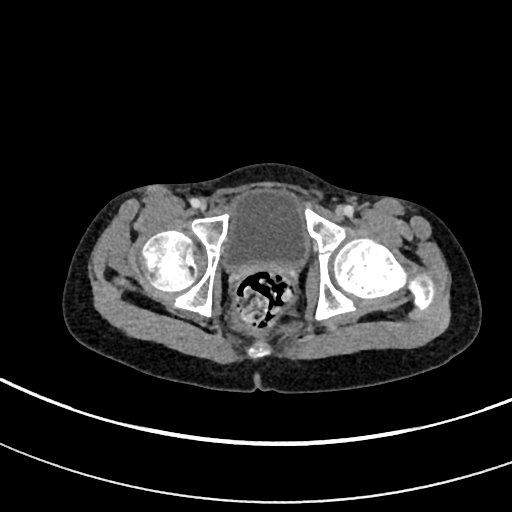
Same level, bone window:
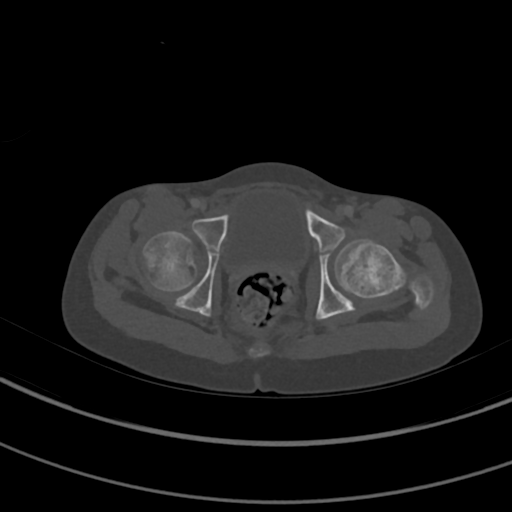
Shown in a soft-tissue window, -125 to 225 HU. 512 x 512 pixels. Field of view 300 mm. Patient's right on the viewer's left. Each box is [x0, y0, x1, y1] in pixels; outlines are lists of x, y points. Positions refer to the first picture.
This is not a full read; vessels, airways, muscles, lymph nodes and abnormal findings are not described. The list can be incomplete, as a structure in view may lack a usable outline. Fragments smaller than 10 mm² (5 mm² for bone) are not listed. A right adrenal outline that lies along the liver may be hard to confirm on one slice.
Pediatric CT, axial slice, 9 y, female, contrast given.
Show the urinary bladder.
Outline 258,189 281,190 298,199 308,242 307,258 300,265 255,263 232,269 225,267 223,256 235,203 248,192; 19.1 cm².
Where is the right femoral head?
Outline 170,230 178,231 192,241 196,251 197,276 193,283 183,289 164,291 153,286 146,277 142,267 141,250 153,235; 9.7 cm².
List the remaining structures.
Rectum: outline 258,269 271,269 290,277 299,289 299,299 293,309 275,326 262,333 251,334 241,331 233,325 229,304 236,283 244,275; 12.1 cm²
Left femoral head: outline 362,238 383,245 408,276 417,273 427,274 434,285 431,302 424,308 417,307 414,293 406,285 378,297 359,297 343,288 334,272 336,256 346,244; 13.7 cm²
Other bones: outline 222,215 227,217 227,230 219,248 219,255 213,275 211,309 209,314 203,315 199,312 179,307 176,304 176,300 203,277 208,267 208,251 192,227 194,221; outline 308,210 338,226 344,233 342,240 329,252 327,272 332,285 351,301 353,309 324,319 319,319 316,316 320,296 321,252 317,242 308,231 306,220 306,212
Skin surface: outline 269,162 302,168 348,190 408,200 434,213 460,244 477,284 481,320 469,346 431,371 382,385 330,393 234,393 145,375 88,349 74,338 62,309 66,276 81,237 108,202 140,186 198,182 243,166